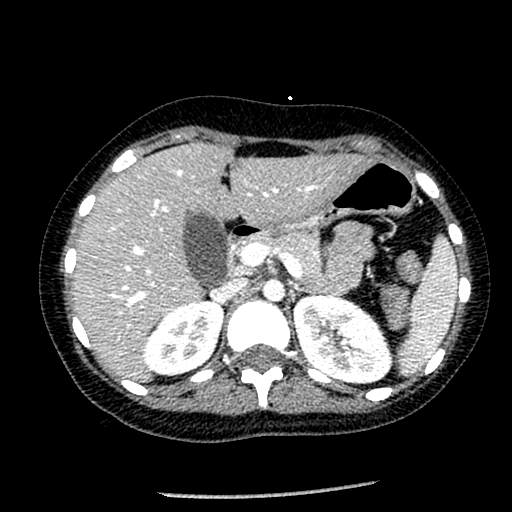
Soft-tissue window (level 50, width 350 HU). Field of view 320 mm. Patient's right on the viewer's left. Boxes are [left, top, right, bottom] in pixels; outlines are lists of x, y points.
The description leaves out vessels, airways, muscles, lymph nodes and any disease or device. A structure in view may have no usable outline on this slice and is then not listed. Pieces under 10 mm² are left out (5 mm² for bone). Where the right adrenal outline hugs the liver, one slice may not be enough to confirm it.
Axial CT, girl, 12 years old, IV and oral contrast given.
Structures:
- Liver: outline 189,142 223,144 233,150 234,156 243,158 349,152 365,154 373,160 320,208 282,225 260,226 242,217 225,220 208,210 184,205 179,214 181,255 187,274 202,296 178,304 162,316 147,336 141,351 142,362 153,378 145,382 131,381 114,374 103,364 78,316 73,278 80,232 99,196 117,175 151,154; area 115.9 cm²
- Right kidney: outline 197,301 214,302 223,309 218,340 211,356 200,366 177,375 163,375 152,371 143,358 149,337 169,312; area 17.0 cm²
- Gallbladder: outline 184,208 207,212 216,217 225,228 230,254 229,274 220,285 208,291 200,288 194,281 184,261 181,243 181,215; area 12.7 cm²
- Duodenum: outline 240,223 260,227 261,237 248,241 234,256 232,256 228,235 231,229 235,225; area 2.6 cm²
- Vertebral canal: [240, 343, 280, 373]
- Pancreas: outline 311,228 318,229 319,247 322,260 321,272 318,275 313,275 306,271 285,249 257,241 263,238 272,238 280,234; area 6.0 cm²
- Stomach: outline 378,160 385,160 398,166 415,185 415,202 404,215 354,213 322,226 285,231 271,236 261,233 265,228 286,226 312,215 370,164; area 16.8 cm²
- Left kidney: outline 311,295 347,299 376,321 392,355 391,366 382,378 372,383 349,383 320,372 308,361 298,341 292,311 299,299; area 25.8 cm²
- Small bowel: outline 352,220 366,222 373,228 371,240 376,250 374,257 366,264 359,284 353,290 344,293 303,291 301,285 305,276 319,277 323,273 323,243 333,237 335,228 340,222; area 13.2 cm²
- Large bowel: [378, 283, 410, 331]; [394, 250, 422, 285]; area 7.8 cm²
- Spleen: outline 439,232 447,237 455,254 455,305 447,331 434,354 419,371 405,378 399,370 397,347 410,329 412,297 422,280 432,254 434,238; area 19.0 cm²
- Bone: [64, 248, 75, 272]; outline 75,317 80,322 87,337 89,343 88,347 85,346 75,334 72,325 73,319; [79, 195, 95, 215]; outline 128,150 132,151 132,154 136,159 135,161 119,171 114,171 112,167 115,161; [121, 380, 147, 395]; [191, 369, 212, 382]; outline 258,300 275,306 281,312 289,329 289,338 283,351 295,352 293,355 287,355 279,349 264,343 255,343 241,351 236,351 229,344 227,326 232,314 242,304; outline 272,367 279,367 281,369 282,377 280,379 274,379 271,382 267,391 267,403 264,407 259,404 258,393 255,386 250,382 243,382 241,380 241,376 242,371 245,369 252,369 260,374 263,374; [308, 368, 330, 382]; [366, 387, 392, 401]; outline 418,173 425,174 435,184 438,190 438,195 436,197 432,197 429,195 419,184 416,178 416,174; [425, 349, 444, 373]; [449, 224, 462, 243]; [458, 277, 470, 301]
- Body surface (skin): outline 208,95 276,104 341,104 376,112 393,120 413,136 461,189 479,222 487,249 490,276 487,314 467,358 446,385 421,408 403,419 360,433 266,435 226,443 188,443 150,435 110,419 76,385 50,338 38,291 40,252 54,208 85,164 137,118 174,100